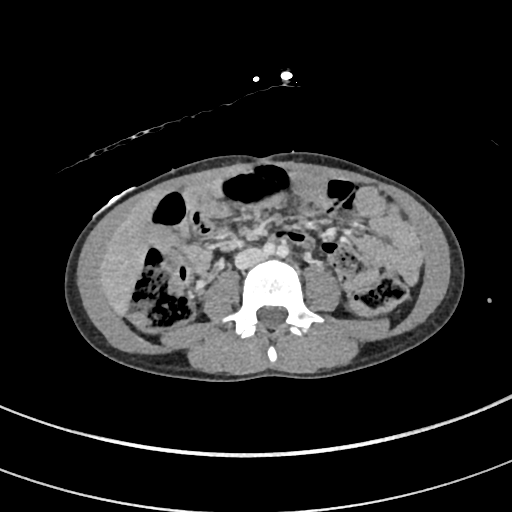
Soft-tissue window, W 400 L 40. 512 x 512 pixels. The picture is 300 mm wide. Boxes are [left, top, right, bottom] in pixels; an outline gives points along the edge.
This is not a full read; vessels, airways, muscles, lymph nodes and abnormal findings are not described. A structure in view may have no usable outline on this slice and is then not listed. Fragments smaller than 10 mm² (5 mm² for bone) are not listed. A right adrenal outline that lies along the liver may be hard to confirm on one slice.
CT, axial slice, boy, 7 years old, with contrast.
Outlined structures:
[{"structure": "liver", "location": ["outline 164,188 168,189 151,210 146,248 125,311 120,316 108,300 102,282 102,263 106,248 132,209 149,194"], "area": "about 12.1 cm² on this slice"},
{"structure": "small intestine", "location": ["outline 217,179 220,180 221,195 218,199 233,213 224,218 211,218 210,221 216,226 228,226 228,229 217,234 202,235 195,233 190,225 188,232 191,238 184,240 186,244 195,244 212,252 207,276 203,278 191,273 189,267 182,262 170,266 161,248 149,242 150,221 157,202 170,190 185,189", "outline 262,163 375,187 387,203 398,207 401,218 411,224 417,235 421,263 414,284 409,285 401,275 398,278 384,275 353,290 345,290 345,284 371,269 369,260 349,239 351,235 370,234 370,219 346,221 325,213 306,215 297,208 300,198 295,194 269,207 249,208 249,205 282,192 277,182 250,169"], "area": "about 44.3 cm² on this slice"},
{"structure": "large intestine", "location": ["outline 150,246 156,246 162,252 170,268 177,264 186,266 189,279 184,290 195,307 195,315 189,322 162,332 143,331 131,323 126,314 132,290", "outline 243,171 252,171 265,176 276,183 280,188 280,191 271,197 251,204 241,204 227,200 222,195 221,182 225,178", "outline 276,229 288,229 305,232 313,237 316,242 316,245 313,249 307,249 284,237 276,239 272,236 272,233", "outline 322,241 336,242 355,250 368,262 369,269 359,277 351,279 342,284 330,266 326,255 319,247", "outline 383,277 390,277 404,284 408,289 407,296 391,311 386,313 371,316 362,316 355,313 349,305 352,293 362,286"], "area": "about 31.3 cm² on this slice"},
{"structure": "skeleton", "location": ["outline 269,260 287,264 295,271 300,284 303,304 323,320 312,321 304,331 302,327 286,321 288,311 284,306 262,305 256,310 257,321 254,324 253,333 242,337 236,331 236,322 233,319 224,321 224,318 241,309 244,282 248,273 258,264", "[268, 347, 276, 361]"]},
{"structure": "outer skin contour", "location": ["outline 287,152 333,156 377,172 414,191 443,217 461,250 463,286 452,314 434,334 395,357 339,375 310,379 258,377 239,381 203,381 141,371 110,359 85,339 66,303 66,266 77,238 109,200 174,168 206,158 244,155 267,159"]}]